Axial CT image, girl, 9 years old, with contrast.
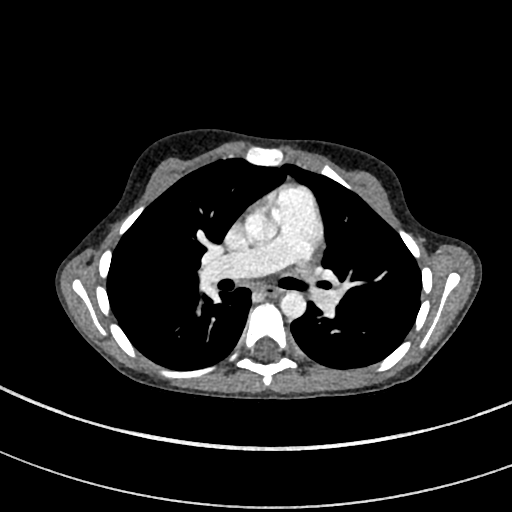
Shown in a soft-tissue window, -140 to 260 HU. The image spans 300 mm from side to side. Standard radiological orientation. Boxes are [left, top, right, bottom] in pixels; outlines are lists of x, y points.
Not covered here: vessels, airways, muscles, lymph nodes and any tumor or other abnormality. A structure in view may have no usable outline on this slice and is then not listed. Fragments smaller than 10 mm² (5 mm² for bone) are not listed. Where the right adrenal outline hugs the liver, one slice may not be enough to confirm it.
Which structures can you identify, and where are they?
Right lung: outline 232,158 269,168 271,188 242,211 220,242 210,240 201,228 195,232 195,239 205,250 196,271 199,299 194,314 201,314 204,296 214,304 222,302 218,286 222,280 230,280 235,289 246,288 251,303 241,333 226,356 197,369 172,369 143,354 120,326 107,290 112,254 144,210 171,186 195,170. Heart at outline 287,183 305,186 317,202 324,233 319,261 305,275 279,275 261,280 240,277 226,262 224,238 252,204. The spinal canal is at outline 263,337 272,338 276,341 279,347 279,354 277,358 271,362 259,361 252,354 252,348 255,342. The esophagus is at [256, 283, 281, 299]. Left lung at outline 285,164 325,176 356,194 398,234 419,268 421,290 415,319 402,341 374,363 345,369 329,367 309,357 292,335 291,324 304,314 309,303 318,308 323,317 331,320 345,293 359,282 352,281 349,275 341,281 322,264 326,248 325,228 314,193 290,175 271,187; [280, 278, 305, 289]. Skeleton: outline 76,279 79,280 85,290 97,321 104,330 105,334 102,334 97,328 85,302 72,287 72,284; [96, 287, 108, 314]; [99, 251, 111, 277]; outline 113,324 116,325 122,331 130,343 134,353 133,356 126,353 115,340 110,329 111,325; outline 139,208 142,209 137,217 122,233 120,233 120,228 125,220; [162, 368, 212, 378]; outline 246,358 253,363 263,365 277,363 282,358 287,358 294,362 296,365 293,368 287,367 274,373 271,376 269,384 266,385 263,381 263,375 247,368 240,367 237,364 239,361; outline 265,304 273,305 280,313 285,334 286,344 284,347 280,347 279,344 267,334 257,339 249,347 246,344 246,334 248,331 250,315 258,306; outline 253,148 278,150 281,153 281,159 276,164 263,165 254,163 248,160 247,158 249,151; outline 325,166 329,167 334,171 349,187 322,173 322,170; outline 406,342 409,342 409,347 403,356 391,367 385,370 380,370 379,368 382,362 396,349; [402, 234, 419, 256]; [416, 301, 429, 329]; outline 451,273 456,273 460,277 460,279 447,295 438,319 425,345 423,347 420,347 420,344 431,327 438,312 445,284 448,276; [422, 268, 432, 292]. Outer skin contour: outline 205,128 267,138 319,140 361,150 379,159 393,172 410,211 419,222 435,232 460,240 474,251 481,267 475,297 453,333 414,376 379,393 358,397 303,401 227,401 189,397 151,389 133,381 116,369 78,331 56,291 56,274 60,265 116,204 136,161 148,147 171,134.